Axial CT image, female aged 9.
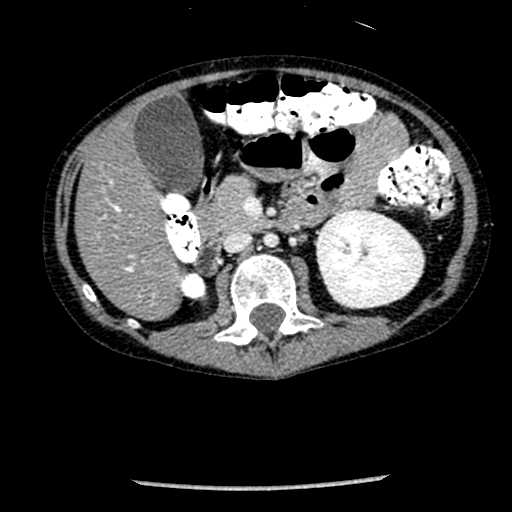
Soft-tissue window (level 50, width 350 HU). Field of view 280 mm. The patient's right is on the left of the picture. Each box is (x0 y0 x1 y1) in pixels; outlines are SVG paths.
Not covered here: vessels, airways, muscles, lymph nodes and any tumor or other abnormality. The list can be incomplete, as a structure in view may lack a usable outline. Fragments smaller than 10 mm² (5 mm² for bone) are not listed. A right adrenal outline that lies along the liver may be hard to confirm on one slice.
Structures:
The liver is at outline M136 103L129 122L130 144L137 163L159 192L163 229L178 271L179 306L172 314L160 319L131 315L105 295L82 260L75 230L76 199L88 155L105 127Z. Gallbladder at outline M165 92H176L186 101L201 139V175L197 185L184 193L172 192L159 185L141 165L132 142L131 127L136 110L150 98Z. The large intestine is at (161 193 199 262); (180 272 205 298); outline M261 72L291 73L335 82L369 94L375 102V110L365 120L318 133L272 128L251 135L217 123L204 113L200 98L209 86Z; outline M422 137L429 138L445 156L454 181L453 207L449 213L436 219L426 216L418 205L397 206L388 202L382 196L377 183L381 169Z. Duodenum at (194 176 220 275); (276 216 295 232). The pancreas is at (215 173 269 235). The small intestine is at outline M377 110L391 111L399 117L408 132L409 144L378 170L376 204L373 207L343 210L313 227L300 225L281 211L287 199L280 194L283 183L260 179L238 159L240 147L259 136L276 131L300 137L317 135L337 127L363 123Z. Spinal canal: (249 303 283 330). The left kidney is at outline M358 210L375 212L397 222L414 237L424 257L421 273L407 293L389 303L366 308L343 305L331 295L317 258V241L325 223L344 212Z. The skeleton is at (84 285 95 301); (128 321 139 328); outline M263 255L280 260L288 268L294 283L297 310L305 316L318 319L321 326L317 329L309 327L306 330L285 334L279 329L286 316L284 309L276 303L264 301L254 306L249 313V322L257 333L247 343L236 344L216 339L217 334L228 329L236 321L237 314L232 297L234 274L245 260Z. Outer skin contour at outline M255 55L310 56L369 70L422 99L465 140L477 160L487 189L491 239L487 260L475 289L462 308L443 326L424 337L372 355L284 379L256 380L195 373L118 353L89 337L64 309L50 284L44 264L42 218L48 179L65 145L100 110L158 74L207 60Z.